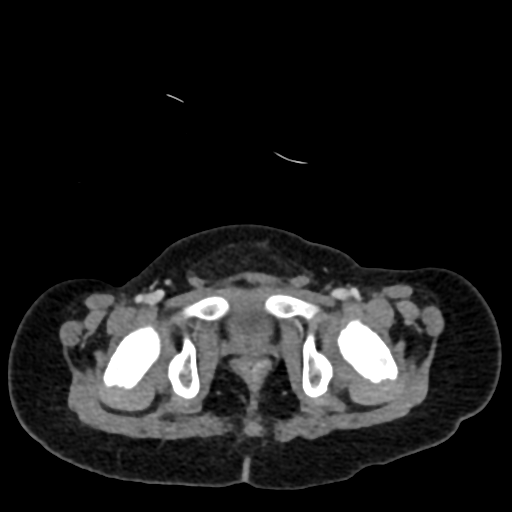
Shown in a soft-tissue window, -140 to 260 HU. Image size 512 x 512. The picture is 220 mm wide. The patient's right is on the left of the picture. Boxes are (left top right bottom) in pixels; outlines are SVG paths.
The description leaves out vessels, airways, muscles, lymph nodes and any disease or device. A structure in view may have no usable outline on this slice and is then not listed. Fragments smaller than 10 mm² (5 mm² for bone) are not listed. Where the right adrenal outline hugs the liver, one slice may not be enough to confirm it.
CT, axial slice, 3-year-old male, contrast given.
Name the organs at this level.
Urinary bladder, rectum, right proximal femur and left proximal femur.
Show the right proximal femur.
Outline M145 325H151L161 339V348L157 360L146 370L132 388L126 389L118 385L106 386L103 380L104 372L116 348L128 333Z.
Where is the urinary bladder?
Outline M239 301H260L263 304L265 312L273 323L271 336L265 343L251 344L241 342L234 339L230 334L227 325L228 318L234 305Z.
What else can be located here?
- Rectum: outline M245 355L261 356L269 360L270 366L262 380L258 382L248 381L243 378L232 367L230 364V361L232 359Z
- Left proximal femur: outline M355 318L359 319L385 344L397 371L396 377L393 380L388 378L378 382L369 381L360 375L341 355L337 341L338 333Z
- Other bones: outline M186 339L193 345L195 349V364L199 382L197 393L190 398H185L177 394L174 391L172 383L168 376L169 365L174 357L182 351L184 341Z; outline M209 297L223 298L227 303V309L221 315L214 319H206L196 315H188L185 313V310L188 307Z; outline M275 295H284L296 298L313 306L315 308V311L309 318L301 314H295L289 317L278 316L266 307V301L271 296Z; outline M310 335L313 338L315 350L325 357L332 368V375L327 383L326 390L322 394L315 397L308 395L304 391L302 385L304 365L303 347Z
- Skin surface: outline M234 224L279 228L337 249L370 266L442 268L465 278L487 302L500 336V372L487 403L445 440L432 447L370 467L334 483L290 491L120 481L76 467L40 445L18 420L6 378L14 335L33 302L52 286L67 280H125L178 240L210 228Z